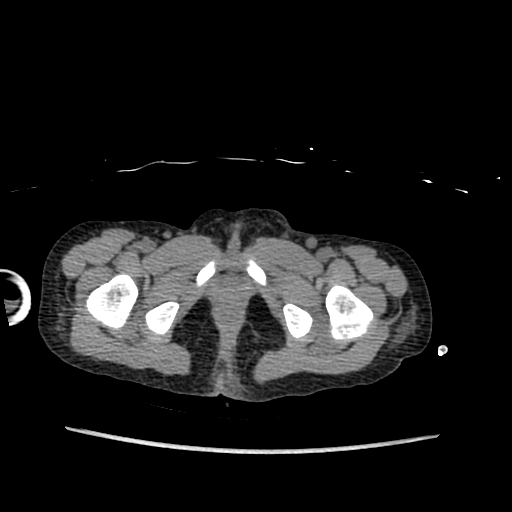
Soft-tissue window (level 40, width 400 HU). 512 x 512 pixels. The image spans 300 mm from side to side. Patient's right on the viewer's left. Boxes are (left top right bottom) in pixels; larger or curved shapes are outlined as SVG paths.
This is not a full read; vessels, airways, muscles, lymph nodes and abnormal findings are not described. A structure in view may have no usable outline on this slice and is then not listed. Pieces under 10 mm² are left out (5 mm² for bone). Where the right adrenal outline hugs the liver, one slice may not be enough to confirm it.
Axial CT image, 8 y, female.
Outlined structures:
Right proximal femur at (87 274 138 328). Left proximal femur: (325 285 372 340). Other bones: (146 302 177 333); (197 263 213 284); (248 261 265 283); (284 304 311 337). The outer skin contour is at outline M244 208L273 210L304 232L377 240L402 250L416 264L429 294L431 338L428 345L388 375L366 385L268 401H237L174 393L89 373L61 359L42 338L38 319L44 264L52 247L71 228L92 220H152L182 227L211 210Z.